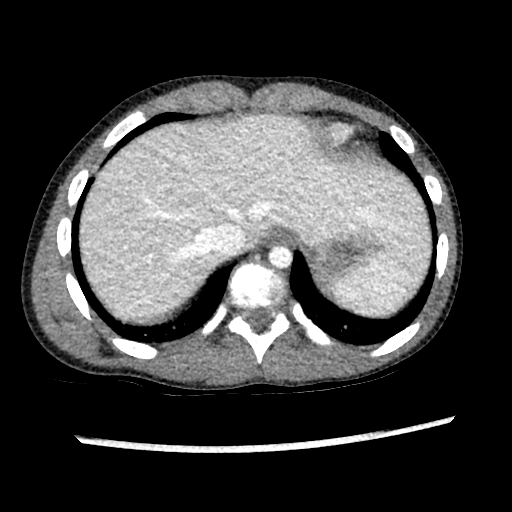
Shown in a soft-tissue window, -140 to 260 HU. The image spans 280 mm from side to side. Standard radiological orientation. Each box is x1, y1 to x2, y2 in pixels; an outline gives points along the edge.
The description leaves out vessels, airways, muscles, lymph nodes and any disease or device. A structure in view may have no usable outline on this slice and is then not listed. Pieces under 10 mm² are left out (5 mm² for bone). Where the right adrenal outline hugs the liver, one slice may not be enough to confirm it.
CT, axial slice, 9-year-old female, contrast-enhanced.
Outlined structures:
| Organ or tissue | Where |
|---|---|
| Right lung | outline [74, 224, 76, 224, 75, 235, 77, 240, 77, 256, 79, 259, 79, 265, 81, 268, 83, 280, 87, 289, 92, 294, 100, 308, 104, 312, 104, 317, 100, 315, 88, 300, 83, 291, 75, 269, 73, 257]; outline [170, 112, 176, 115, 180, 115, 182, 117, 172, 119, 169, 121, 163, 121, 156, 125, 152, 125, 134, 135, 123, 144, 120, 144, 120, 142, 126, 135, 128, 135, 138, 127, 149, 122, 155, 116]; outline [226, 269, 228, 270, 227, 279, 225, 282, 225, 288, 223, 290, 221, 298, 211, 314, 200, 325, 189, 331, 186, 328, 187, 324, 183, 319, 183, 316, 194, 307, 200, 307, 199, 302, 213, 278, 217, 274]; area 6.1 cm² |
| Liver | outline [242, 114, 301, 118, 313, 126, 321, 142, 335, 156, 370, 155, 401, 172, 414, 187, 427, 214, 430, 256, 423, 281, 418, 281, 409, 264, 398, 255, 359, 235, 343, 231, 309, 243, 284, 227, 273, 225, 246, 251, 220, 260, 194, 293, 168, 316, 148, 323, 136, 323, 111, 313, 86, 277, 79, 245, 84, 203, 97, 176, 116, 153, 150, 130, 167, 124]; area 132.6 cm² |
| Vertebral canal | x1=245 y1=308 x2=273 y2=331 |
| Esophagus | x1=259 y1=227 x2=297 y2=247; area 1.6 cm² |
| Left lung | outline [296, 253, 299, 253, 303, 259, 312, 288, 321, 298, 344, 314, 364, 320, 391, 321, 406, 312, 426, 288, 426, 297, 417, 314, 398, 331, 371, 343, 356, 343, 347, 337, 342, 338, 323, 328, 304, 310, 290, 284]; outline [382, 133, 388, 135, 405, 153, 413, 169, 422, 182, 422, 192, 410, 175, 386, 156, 380, 144, 380, 135]; area 12.2 cm² |
| Stomach | outline [339, 233, 352, 234, 386, 251, 375, 253, 324, 289, 314, 276, 310, 259, 310, 248]; area 7.1 cm² |
| Heart | x1=316 y1=119 x2=369 y2=156; area 4.5 cm² |
| Spleen | outline [380, 253, 391, 254, 409, 267, 417, 282, 414, 295, 391, 315, 382, 318, 361, 315, 338, 304, 331, 294, 333, 286, 349, 272]; area 11.6 cm² |
| Bone | x1=56 y1=218 x2=71 y2=254; outline [68, 275, 71, 275, 75, 279, 85, 298, 89, 313, 88, 317, 86, 317, 78, 309, 70, 296, 66, 286, 66, 277]; outline [84, 170, 87, 172, 87, 179, 77, 200, 71, 204, 68, 201, 68, 189, 75, 176]; outline [136, 112, 140, 112, 144, 120, 127, 132, 120, 139, 111, 145, 106, 146, 104, 142, 110, 132, 125, 118]; x1=114 y1=338 x2=155 y2=358; x1=203 y1=307 x2=225 y2=332; outline [279, 314, 282, 314, 285, 317, 288, 322, 288, 326, 271, 342, 260, 360, 258, 360, 256, 357, 254, 350, 248, 341, 242, 335, 236, 333, 229, 327, 230, 322, 233, 319, 239, 317, 249, 326, 255, 334, 262, 335, 270, 330, 272, 324]; x1=231 y1=264 x2=281 y2=306; outline [296, 305, 298, 305, 303, 314, 325, 334, 329, 340, 327, 343, 320, 344, 309, 336, 305, 326, 298, 321, 294, 316, 293, 309]; outline [413, 324, 417, 324, 418, 328, 416, 332, 405, 343, 388, 353, 382, 355, 374, 354, 374, 351, 387, 340]; outline [393, 126, 401, 129, 409, 136, 413, 143, 412, 151, 405, 151, 395, 140, 391, 132, 391, 128]; x1=425 y1=176 x2=441 y2=203; x1=436 y1=235 x2=448 y2=274 |
| Body surface (skin) | outline [202, 75, 305, 76, 348, 84, 388, 105, 430, 147, 453, 188, 461, 223, 462, 251, 451, 307, 440, 328, 422, 348, 387, 369, 348, 381, 299, 387, 250, 385, 202, 391, 179, 389, 132, 377, 83, 373, 56, 359, 40, 344, 24, 313, 21, 276, 30, 229, 54, 172, 76, 143, 128, 97, 165, 81] |